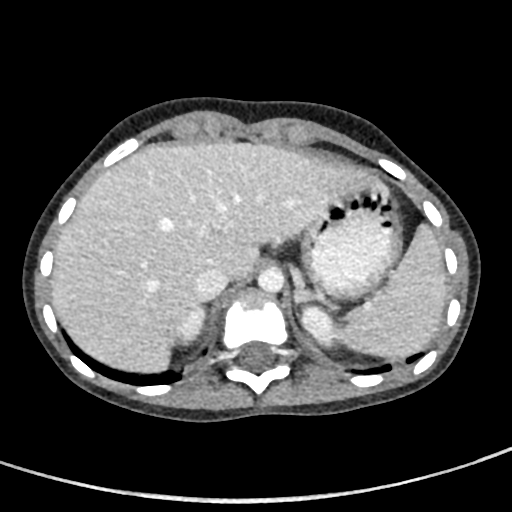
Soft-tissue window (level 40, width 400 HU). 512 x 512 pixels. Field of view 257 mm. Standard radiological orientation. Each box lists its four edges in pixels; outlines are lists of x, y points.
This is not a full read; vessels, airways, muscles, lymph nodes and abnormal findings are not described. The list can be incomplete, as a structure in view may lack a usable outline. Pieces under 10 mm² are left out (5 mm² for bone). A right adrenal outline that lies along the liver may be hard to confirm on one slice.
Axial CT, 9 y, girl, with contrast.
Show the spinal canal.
At left=240, top=341, right=275, bottom=372.
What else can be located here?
- Liver: outline (204, 142) (276, 147) (343, 162) (373, 176) (332, 200) (298, 232) (260, 245) (255, 264) (241, 279) (229, 280) (214, 265) (202, 268) (192, 281) (197, 302) (183, 309) (173, 322) (174, 347) (165, 368) (156, 372) (139, 372) (108, 365) (89, 354) (69, 336) (52, 305) (52, 267) (64, 226) (86, 190) (119, 161) (140, 150)
- Right lung: outline (88, 362) (93, 363) (105, 371) (109, 371) (115, 375) (119, 375) (122, 377) (133, 378) (138, 380) (153, 380) (167, 378) (169, 375) (174, 375) (175, 379) (169, 382) (161, 383) (134, 383) (104, 374) (92, 367)
- Right kidney: left=174, top=306, right=206, bottom=345
- Left adrenal gland: outline (291, 264) (301, 272) (309, 289) (314, 294) (325, 300) (333, 302) (338, 307) (338, 310) (334, 311) (314, 300) (305, 301) (295, 305) (293, 299) (294, 282) (289, 268)
- Left kidney: left=300, top=304, right=337, bottom=347
- Stomach: outline (371, 178) (380, 179) (397, 201) (402, 225) (401, 255) (386, 280) (373, 293) (354, 301) (337, 301) (320, 290) (306, 274) (301, 258) (302, 236) (307, 225) (322, 210)
- Spleen: outline (421, 222) (430, 226) (437, 240) (446, 280) (444, 310) (433, 338) (420, 351) (401, 357) (383, 357) (345, 346) (340, 342) (338, 332) (342, 319) (354, 307) (376, 299) (383, 292)
- Bones: left=40, top=251, right=52, bottom=275; left=43, top=305, right=56, bottom=331; left=58, top=198, right=75, bottom=223; left=70, top=356, right=93, bottom=377; outline (130, 139) (134, 139) (138, 143) (137, 147) (117, 161) (108, 166) (105, 166) (104, 161) (108, 155) (120, 145); left=137, top=385, right=169, bottom=395; left=224, top=301, right=286, bottom=347; outline (284, 365) (289, 368) (287, 375) (282, 378) (271, 380) (259, 393) (257, 393) (245, 382) (232, 380) (226, 374) (228, 371) (235, 368) (259, 376) (265, 371); left=351, top=375, right=382, bottom=387; left=379, top=159, right=405, bottom=179; left=414, top=351, right=436, bottom=374; left=423, top=201, right=442, bottom=226; left=445, top=248, right=456, bottom=273; left=447, top=299, right=460, bottom=325
- Skin surface: outline (189, 97) (301, 101) (345, 110) (381, 130) (446, 192) (473, 233) (479, 253) (480, 275) (473, 314) (463, 341) (453, 360) (438, 377) (403, 397) (340, 413) (273, 414) (195, 422) (151, 416) (110, 403) (77, 385) (58, 367) (38, 339) (24, 304) (24, 259) (36, 223) (65, 179) (116, 124) (148, 106)